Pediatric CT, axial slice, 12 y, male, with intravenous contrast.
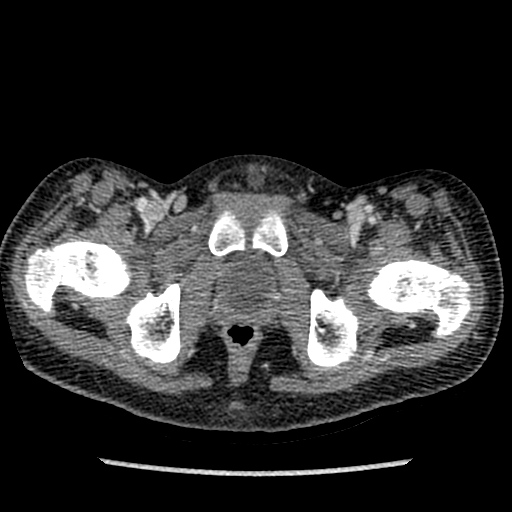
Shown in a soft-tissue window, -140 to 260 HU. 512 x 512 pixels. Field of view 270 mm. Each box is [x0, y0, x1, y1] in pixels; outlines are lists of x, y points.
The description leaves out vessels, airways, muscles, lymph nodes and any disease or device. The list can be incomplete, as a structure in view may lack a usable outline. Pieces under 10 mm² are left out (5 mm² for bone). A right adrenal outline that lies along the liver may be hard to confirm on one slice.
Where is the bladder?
Outline 248,255 266,260 271,266 276,280 277,293 271,312 265,318 255,321 229,317 220,310 217,299 219,282 225,268 233,260.
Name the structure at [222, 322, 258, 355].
Rectum.
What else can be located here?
Upper right femur: outline 78,241 104,244 116,251 128,270 128,285 116,295 93,297 66,283 59,283 51,295 52,308 45,310 37,306 30,298 25,284 28,259 40,248 51,249
Upper left femur: outline 404,260 416,260 442,268 459,275 467,283 469,308 464,319 452,331 437,335 435,331 439,317 429,310 397,311 384,307 368,295 368,285 381,267
Remaining bones: outline 171,284 177,284 180,289 178,309 180,348 171,361 155,362 138,354 132,346 132,331 127,317 131,309 149,292 157,297; [208, 212, 243, 256]; [253, 214, 287, 256]; outline 315,290 320,290 330,301 342,299 346,308 357,319 356,347 352,351 353,354 347,360 334,366 315,364 307,353 310,297
Body surface (skin): outline 243,154 289,160 346,185 418,169 446,172 466,184 479,200 489,221 503,280 499,329 481,366 462,383 430,396 334,423 277,433 205,431 159,423 62,389 32,372 18,350 1,300 0,241 1,233 40,181 62,164 79,158 108,160 158,180 169,181 213,160